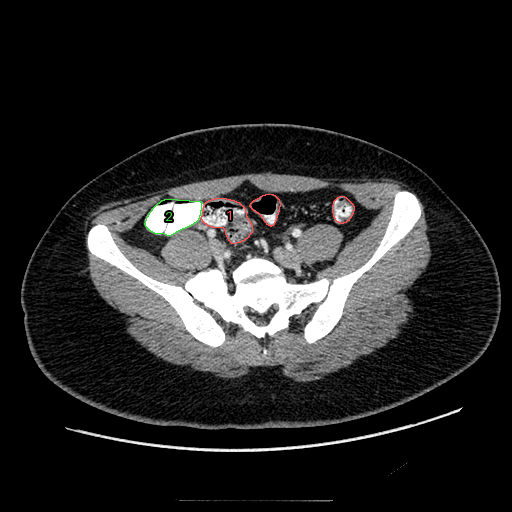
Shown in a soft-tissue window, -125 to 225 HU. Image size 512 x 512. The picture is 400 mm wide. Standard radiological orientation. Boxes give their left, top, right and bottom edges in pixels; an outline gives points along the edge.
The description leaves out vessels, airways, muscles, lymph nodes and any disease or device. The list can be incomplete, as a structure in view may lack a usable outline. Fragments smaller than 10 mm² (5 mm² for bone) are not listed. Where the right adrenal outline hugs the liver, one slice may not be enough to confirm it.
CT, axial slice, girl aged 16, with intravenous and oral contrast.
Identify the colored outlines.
1: large intestine
2: small intestine
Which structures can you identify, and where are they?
- Small intestine: outline (164, 199) (200, 201) (202, 203) (198, 220) (171, 235) (166, 235) (163, 233) (157, 234) (150, 231) (144, 224) (146, 217) (152, 208)
- Large intestine: outline (215, 198) (234, 200) (239, 202) (245, 208) (246, 215) (252, 225) (252, 232) (247, 238) (240, 242) (231, 243) (222, 227) (212, 227) (202, 221) (201, 216) (204, 203); outline (265, 194) (275, 195) (280, 202) (276, 220) (274, 224) (271, 226) (266, 224) (261, 216) (249, 206) (253, 200); outline (339, 196) (346, 197) (354, 206) (354, 210) (351, 217) (349, 220) (343, 223) (340, 223) (335, 220) (332, 211) (333, 201)
- Bones: outline (399, 192) (408, 192) (415, 197) (420, 207) (419, 217) (406, 234) (352, 284) (340, 318) (325, 335) (313, 342) (305, 338) (305, 328) (327, 294) (319, 301) (310, 302) (299, 313) (292, 314) (286, 327) (272, 334) (266, 331) (258, 337) (241, 324) (226, 321) (188, 291) (192, 301) (210, 315) (224, 334) (222, 343) (212, 346) (186, 329) (179, 314) (163, 296) (93, 254) (88, 247) (90, 231) (103, 225) (136, 269) (156, 281) (180, 287) (186, 292) (186, 282) (199, 273) (215, 270) (222, 275) (226, 293) (231, 297) (238, 285) (233, 273) (244, 262) (254, 258) (271, 262) (280, 271) (248, 275) (238, 282) (243, 286) (279, 277) (294, 285) (326, 279) (329, 289) (335, 279) (359, 269) (373, 256) (386, 232) with a hole (273, 303) (279, 310) (267, 326) (257, 326) (244, 313) (247, 305) (262, 313)
- Skin surface: outline (259, 123) (312, 126) (365, 140) (409, 161) (441, 188) (477, 230) (497, 271) (501, 294) (499, 318) (484, 352) (459, 376) (410, 403) (379, 415) (329, 427) (192, 429) (147, 425) (94, 409) (55, 385) (39, 368) (28, 346) (21, 291) (30, 258) (61, 208) (94, 178) (166, 138) (203, 128)